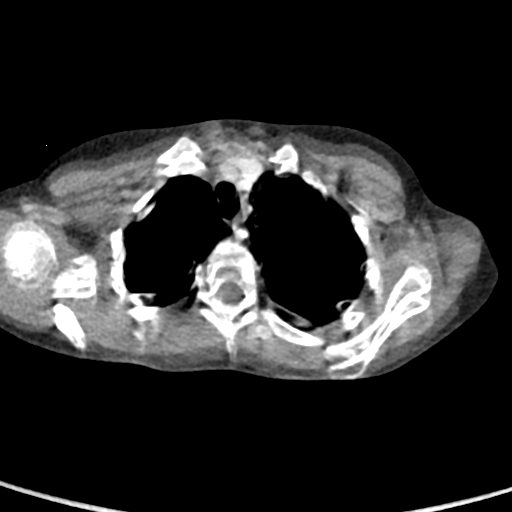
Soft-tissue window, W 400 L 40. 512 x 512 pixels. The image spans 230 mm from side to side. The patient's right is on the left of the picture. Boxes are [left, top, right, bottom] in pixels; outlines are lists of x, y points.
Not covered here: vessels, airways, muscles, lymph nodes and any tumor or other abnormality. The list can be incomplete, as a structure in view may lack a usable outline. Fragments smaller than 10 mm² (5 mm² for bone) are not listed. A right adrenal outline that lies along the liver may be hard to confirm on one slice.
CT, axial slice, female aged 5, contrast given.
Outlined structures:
Right lung: outline 181,178 207,185 217,206 230,217 221,218 222,223 214,231 205,256 191,262 187,273 192,280 186,291 171,301 162,302 155,291 134,291 129,287 125,271 128,256 126,234 133,224 138,224 151,213 161,192 172,180. Left lung: outline 268,175 286,181 296,178 306,186 305,191 310,196 336,207 348,220 363,250 363,259 357,268 361,282 358,289 352,296 338,299 325,318 314,319 298,313 272,296 264,261 252,242 253,235 261,227 255,203 266,189. Esophagus at [232, 214, 244, 225]. Bones at outline 19,224 23,224 18,227 20,230 28,230 30,228 35,231 42,230 50,240 55,255 55,259 53,259 51,257 49,258 49,253 44,249 39,251 37,253 39,259 34,266 37,273 35,276 25,279 12,275 13,271 7,266 7,261 4,256 4,246 10,238 9,234 12,233; outline 83,256 86,256 94,262 94,267 96,271 96,276 94,279 94,294 88,297 55,297 53,295 56,291 56,289 53,287 54,281 62,273 71,269 76,270 80,268 82,265 76,263 73,260; outline 57,304 66,306 73,312 84,334 82,338 84,344 82,347 76,344 77,342 75,339 70,339 60,330 54,321 55,313 53,308; outline 119,229 121,230 121,248 123,253 123,259 121,263 121,277 125,289 125,296 121,301 120,295 111,284 113,280 111,276 111,269 115,259 112,254 113,250 110,236 113,232; [128, 294, 157, 322]; [132, 190, 153, 211]; outline 182,138 187,139 197,146 199,151 195,154 195,156 203,164 203,169 200,169 196,172 178,172 174,175 158,173 159,170 163,170 168,166 166,163 158,162 158,158; outline 227,241 236,243 245,249 252,259 254,268 252,287 255,291 255,300 239,311 231,319 231,322 233,324 239,323 251,311 256,314 253,321 236,330 233,342 229,347 227,343 229,339 202,314 201,310 213,310 208,303 198,296 199,292 210,290 211,285 206,279 212,269 208,266 212,263 211,260 217,246 with a hole 226,268 237,269 242,276 238,283 245,284 244,292 246,296 236,306 225,305 214,296 219,285 226,279 225,276 221,278 215,276 219,271; outline 268,311 274,314 289,326 301,332 314,336 320,339 322,342 316,345 302,345 294,343 277,335 264,317 263,312; [270, 145, 297, 172]; [304, 172, 325, 191]; outline 410,267 422,267 427,270 430,277 430,288 421,296 429,300 428,306 408,317 393,329 366,364 361,360 345,367 332,369 332,366 349,358 341,354 327,354 325,352 328,347 351,340 371,325 383,313 392,290; [343, 305, 363, 329]; [352, 209, 369, 245]; [366, 259, 381, 294]. Skin surface: outline 221,118 341,125 367,132 392,146 409,162 436,201 468,216 483,231 497,265 496,282 487,300 459,328 409,363 384,375 349,381 288,381 225,371 165,372 77,359 1,333 1,187 31,177 62,152 102,134.